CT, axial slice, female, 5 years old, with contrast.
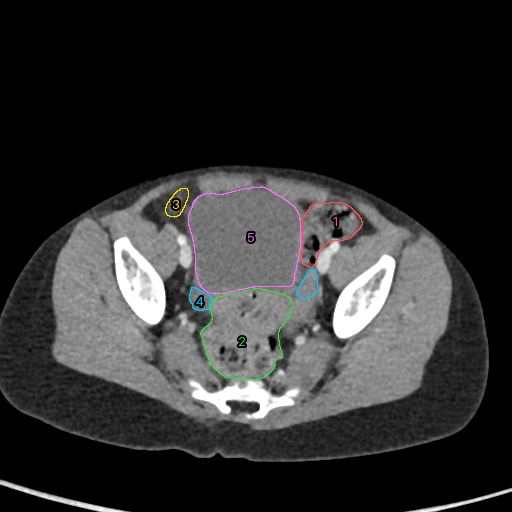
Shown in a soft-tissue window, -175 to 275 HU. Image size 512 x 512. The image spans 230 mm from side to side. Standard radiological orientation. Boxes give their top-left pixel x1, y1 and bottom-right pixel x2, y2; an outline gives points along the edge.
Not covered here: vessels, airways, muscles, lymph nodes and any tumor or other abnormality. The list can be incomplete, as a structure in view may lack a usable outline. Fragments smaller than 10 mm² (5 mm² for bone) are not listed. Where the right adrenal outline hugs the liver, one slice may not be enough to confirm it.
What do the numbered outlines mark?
1: large intestine
2: rectum
3: small intestine
4: gonads (ovaries)
5: urinary bladder
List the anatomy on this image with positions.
[{"structure": "small intestine", "location": ["x1=165 y1=188 x2=188 y2=217"]},
{"structure": "large intestine", "location": ["x1=300 y1=202 x2=362 y2=267"]},
{"structure": "urinary bladder", "location": ["outline [260, 186, 287, 200, 299, 214, 300, 249, 293, 283, 290, 286, 255, 286, 226, 293, 209, 293, 200, 286, 195, 272, 194, 246, 188, 225, 192, 203, 204, 193, 222, 194]"]},
{"structure": "rectum", "location": ["outline [254, 288, 278, 292, 291, 299, 290, 315, 278, 332, 282, 357, 275, 360, 274, 368, 264, 377, 225, 377, 210, 363, 200, 333, 211, 321, 210, 305, 217, 296]"]},
{"structure": "gonads (ovaries)", "location": ["x1=189 y1=287 x2=212 y2=310", "x1=296 y1=269 x2=317 y2=298"]},
{"structure": "bones", "location": ["outline [121, 237, 126, 237, 129, 240, 162, 281, 165, 306, 161, 318, 156, 323, 150, 324, 137, 315, 119, 288, 115, 269, 114, 243]", "outline [249, 380, 260, 382, 260, 386, 272, 397, 281, 397, 293, 389, 297, 389, 298, 391, 291, 397, 293, 401, 291, 405, 274, 407, 263, 417, 255, 418, 247, 417, 247, 415, 251, 415, 260, 409, 260, 404, 257, 401, 227, 399, 225, 404, 230, 410, 228, 413, 224, 413, 213, 403, 194, 397, 192, 393, 195, 388, 190, 384, 191, 381, 194, 381, 208, 393, 215, 393, 235, 384, 237, 384, 239, 388, 244, 388]", "outline [384, 254, 394, 260, 394, 270, 382, 306, 358, 332, 347, 337, 339, 337, 333, 327, 333, 316, 338, 298, 353, 280, 374, 265]"]},
{"structure": "skin surface", "location": ["outline [216, 161, 283, 163, 337, 176, 403, 210, 454, 252, 477, 290, 488, 343, 485, 390, 475, 413, 462, 428, 436, 441, 386, 453, 270, 463, 109, 445, 52, 427, 1, 399, 1, 301, 37, 248, 80, 213, 137, 182, 174, 168]"]}]